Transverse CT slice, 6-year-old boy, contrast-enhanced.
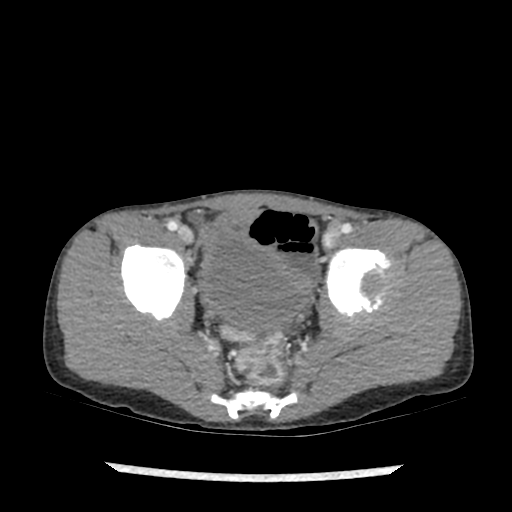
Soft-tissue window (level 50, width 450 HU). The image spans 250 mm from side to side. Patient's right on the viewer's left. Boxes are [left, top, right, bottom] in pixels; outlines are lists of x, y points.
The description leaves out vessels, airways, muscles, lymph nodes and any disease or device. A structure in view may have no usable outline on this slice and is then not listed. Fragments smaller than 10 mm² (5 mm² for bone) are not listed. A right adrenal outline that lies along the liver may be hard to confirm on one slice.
Structures:
[{"structure": "large intestine", "location": ["[189, 211, 208, 248]", "[218, 322, 257, 342]"]},
{"structure": "urinary bladder", "location": ["outline 223,219 229,232 258,248 273,252 304,283 307,296 303,306 280,327 271,330 245,327 224,317 208,303 202,283 204,259 210,236"]},
{"structure": "small intestine", "location": ["outline 243,208 294,211 305,214 316,222 318,226 316,245 321,275 313,291 310,291 303,279 274,251 256,245 228,228 228,212"]},
{"structure": "rectum", "location": ["[236, 330, 286, 388]"]},
{"structure": "skeleton", "location": ["outline 133,245 171,250 183,263 183,290 175,308 167,317 158,319 148,312 139,311 125,293 122,260 125,250", "outline 248,391 265,392 273,398 277,399 281,399 293,394 296,397 296,399 292,403 285,405 275,416 272,416 270,411 260,404 252,407 243,406 237,412 237,415 235,417 231,417 229,415 228,410 224,405 216,403 212,399 213,396 217,396 223,400 231,400 238,394", "outline 348,248 377,250 388,261 386,267 381,270 371,269 361,279 360,291 362,294 372,304 377,300 379,300 379,304 370,311 361,310 351,315 342,313 337,309 328,295 327,286 328,271 333,257 341,250"]},
{"structure": "outer skin contour", "location": ["outline 231,190 286,192 386,210 407,216 431,230 453,253 467,288 473,359 464,382 449,392 415,398 354,421 313,428 244,433 152,419 97,403 61,385 46,364 43,330 52,273 70,238 87,222 115,208"]}]